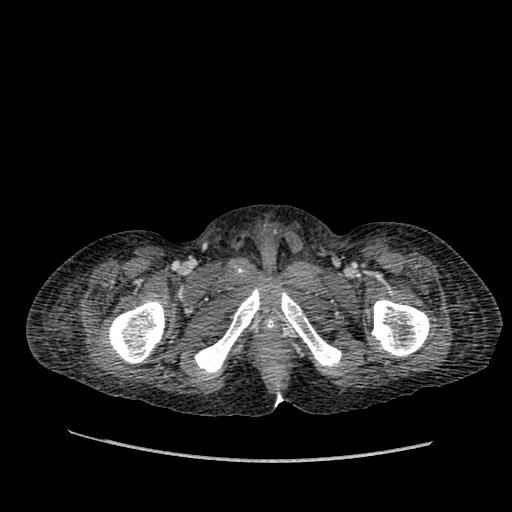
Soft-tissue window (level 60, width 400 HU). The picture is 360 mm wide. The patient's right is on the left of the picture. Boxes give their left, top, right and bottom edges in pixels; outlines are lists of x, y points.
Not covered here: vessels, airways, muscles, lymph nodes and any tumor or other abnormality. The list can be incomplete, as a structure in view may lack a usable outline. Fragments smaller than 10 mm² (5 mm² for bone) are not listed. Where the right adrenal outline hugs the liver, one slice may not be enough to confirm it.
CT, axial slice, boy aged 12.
On this slice:
[{"structure": "right proximal femur", "location": ["left=109, top=302, right=164, bottom=362"]},
{"structure": "rectum", "location": ["left=252, top=334, right=289, bottom=386"]},
{"structure": "prostate", "location": ["left=260, top=315, right=280, bottom=333"]},
{"structure": "left proximal femur", "location": ["left=372, top=300, right=428, bottom=355"]},
{"structure": "other bones", "location": ["outline (255, 290) (258, 292) (258, 309) (253, 314) (249, 323) (242, 329) (230, 346) (220, 367) (214, 372) (205, 372) (206, 371) (198, 365) (195, 360) (195, 356) (200, 351) (215, 344) (225, 335) (234, 320) (234, 315) (240, 306)", "outline (283, 294) (285, 294) (306, 314) (310, 320) (309, 323) (313, 330) (328, 345) (340, 352) (341, 355) (337, 363) (331, 365) (323, 365) (316, 359) (309, 346) (291, 326) (292, 325) (285, 316) (281, 303)"]},
{"structure": "skin surface", "location": ["outline (257, 204) (299, 208) (339, 233) (373, 222) (399, 222) (417, 226) (439, 237) (476, 272) (499, 309) (499, 332) (487, 362) (478, 371) (457, 381) (425, 387) (361, 409) (321, 415) (285, 403) (264, 415) (208, 416) (105, 395) (48, 369) (34, 357) (26, 337) (26, 322) (32, 302) (49, 276) (77, 251) (100, 238) (129, 230) (145, 230) (174, 242) (185, 242) (196, 237) (222, 214)"]}]